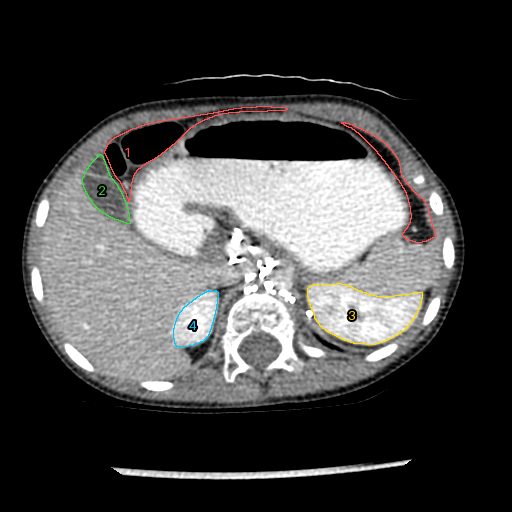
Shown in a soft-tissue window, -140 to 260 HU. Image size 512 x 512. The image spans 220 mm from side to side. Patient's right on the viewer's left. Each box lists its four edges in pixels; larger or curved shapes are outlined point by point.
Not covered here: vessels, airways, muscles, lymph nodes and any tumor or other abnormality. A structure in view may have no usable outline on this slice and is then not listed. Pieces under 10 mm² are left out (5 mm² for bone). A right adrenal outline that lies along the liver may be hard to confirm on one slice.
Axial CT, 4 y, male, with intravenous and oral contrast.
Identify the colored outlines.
1: large intestine
2: gallbladder
3: left kidney
4: right kidney
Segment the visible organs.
Spinal canal: left=238, top=332, right=281, bottom=368
Liver: outline (78, 168) (82, 169) (79, 185) (83, 194) (104, 217) (163, 254) (198, 266) (230, 267) (239, 275) (232, 284) (214, 285) (191, 294) (174, 313) (168, 327) (169, 339) (174, 347) (186, 354) (189, 363) (176, 375) (149, 379) (110, 375) (75, 348) (57, 324) (44, 284) (44, 237) (53, 200)
Gallbladder: outline (99, 154) (103, 156) (109, 174) (123, 195) (127, 204) (130, 223) (114, 219) (100, 211) (92, 203) (83, 187) (82, 177) (90, 163)
Stomach: outline (258, 113) (299, 114) (338, 125) (355, 134) (376, 155) (400, 188) (407, 210) (405, 224) (383, 233) (357, 259) (328, 273) (302, 267) (292, 254) (248, 227) (231, 209) (216, 203) (187, 201) (183, 204) (185, 212) (213, 219) (212, 227) (194, 256) (165, 249) (142, 235) (134, 225) (131, 211) (138, 174) (194, 128) (224, 116)
Large intestine: outline (256, 106) (287, 109) (229, 112) (197, 123) (164, 152) (136, 171) (128, 201) (104, 153) (111, 139) (132, 128) (151, 122); outline (341, 122) (352, 124) (373, 134) (392, 150) (399, 161) (402, 176) (411, 188) (423, 198) (427, 205) (436, 234) (435, 237) (426, 241) (415, 242) (402, 235) (411, 217) (410, 207) (404, 189) (377, 152) (357, 132)
Right kidney: left=173, top=290, right=218, bottom=347
Left kidney: outline (336, 283) (377, 296) (422, 292) (422, 298) (414, 318) (397, 335) (375, 344) (353, 343) (322, 328) (314, 318) (308, 301) (307, 288) (310, 285)
Bones: left=32, top=268, right=42, bottom=300; left=36, top=200, right=48, bottom=226; left=64, top=343, right=93, bottom=371; left=142, top=381, right=172, bottom=391; outline (253, 293) (272, 295) (283, 304) (293, 323) (291, 346) (302, 365) (296, 371) (283, 368) (268, 369) (282, 351) (282, 345) (274, 335) (260, 329) (244, 336) (237, 347) (237, 353) (249, 367) (237, 373) (233, 381) (227, 381) (224, 376) (226, 360) (223, 336) (227, 331) (228, 316) (235, 303); left=302, top=345, right=323, bottom=357; left=366, top=343, right=396, bottom=361; left=423, top=297, right=439, bottom=324; left=429, top=192, right=443, bottom=214; left=443, top=238, right=454, bottom=267
Skin surface: outline (298, 93) (340, 94) (375, 107) (404, 134) (448, 190) (461, 223) (464, 256) (455, 296) (436, 334) (413, 358) (383, 379) (358, 391) (319, 401) (238, 411) (181, 412) (122, 401) (88, 385) (63, 363) (42, 334) (24, 288) (22, 244) (26, 219) (47, 174) (67, 150) (95, 125) (137, 104) (199, 95)